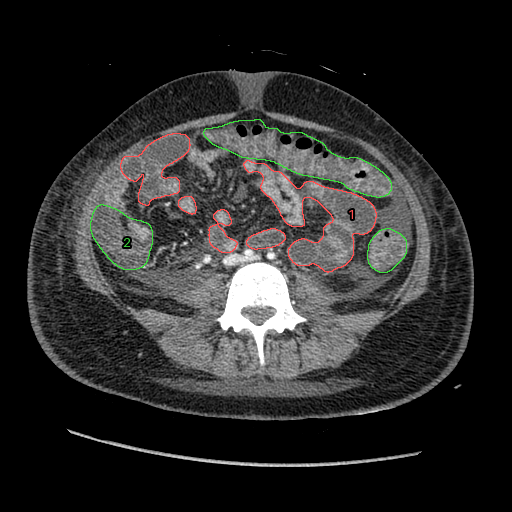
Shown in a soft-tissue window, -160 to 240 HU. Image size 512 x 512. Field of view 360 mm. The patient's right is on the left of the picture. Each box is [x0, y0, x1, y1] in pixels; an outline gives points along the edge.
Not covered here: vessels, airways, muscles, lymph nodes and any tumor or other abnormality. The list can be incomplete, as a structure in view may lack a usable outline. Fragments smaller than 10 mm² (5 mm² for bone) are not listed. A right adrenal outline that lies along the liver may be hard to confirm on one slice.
Pediatric CT, axial slice, female, 12 years old, with intravenous contrast.
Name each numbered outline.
1: small intestine
2: large intestine
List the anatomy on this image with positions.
The large intestine is at outline 100,204 115,208 130,218 141,220 150,225 152,244 147,261 142,267 123,269 113,263 99,247 92,236 90,221 94,209; outline 254,119 260,119 266,127 277,128 284,133 302,132 322,142 338,156 357,157 370,163 389,178 391,190 380,197 366,195 337,181 296,173 273,161 241,157 212,144 203,134 205,128; [367, 228, 406, 272]. Small intestine at outline 172,133 185,134 189,138 190,144 188,151 167,165 161,173 165,178 176,177 179,180 179,191 154,198 148,205 142,204 138,201 138,192 143,175 136,181 128,179 121,171 121,160 124,156 137,156 154,140; [178, 196, 196, 214]; outline 220,209 224,209 228,212 231,219 231,223 229,225 219,223 218,225 228,237 237,242 235,248 230,252 221,252 213,247 209,242 208,229 210,226 217,223 213,218 213,214; outline 246,160 264,163 272,170 281,172 297,188 306,181 313,181 325,187 351,192 369,201 376,212 375,222 367,233 352,235 351,259 328,272 313,263 297,265 292,262 288,256 290,245 301,238 317,242 323,235 323,227 333,219 316,200 305,197 302,201 304,225 287,224 272,200 261,190 262,175 245,169 243,163; [246, 228, 285, 249]. Bones at outline 258,262 273,266 280,272 284,277 293,310 304,318 292,329 285,327 278,332 270,328 264,332 262,363 252,332 248,328 242,328 236,332 231,325 224,329 218,319 225,311 229,287 236,272 248,264 with a hole 246,305 271,305 276,313 259,325 252,324 237,315 237,311. The skin surface is at outline 212,70 292,72 335,86 366,104 389,123 444,183 457,206 469,240 473,262 473,313 467,344 459,361 428,392 397,407 347,417 256,421 202,417 166,411 88,387 63,372 44,352 30,322 26,276 34,223 50,186 81,148 136,101 172,80.